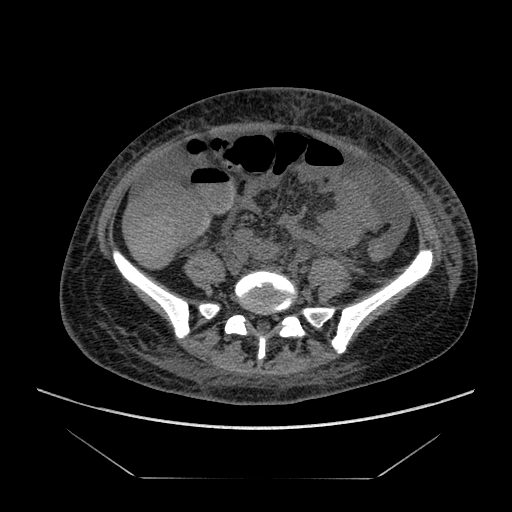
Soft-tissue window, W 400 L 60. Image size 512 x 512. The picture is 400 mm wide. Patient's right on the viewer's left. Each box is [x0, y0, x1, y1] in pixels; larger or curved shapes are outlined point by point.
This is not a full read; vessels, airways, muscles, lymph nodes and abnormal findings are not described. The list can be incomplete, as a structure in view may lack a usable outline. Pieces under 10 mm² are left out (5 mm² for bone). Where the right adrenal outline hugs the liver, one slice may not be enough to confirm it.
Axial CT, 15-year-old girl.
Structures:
Small intestine: outline 243,227 248,228 262,239 278,244 280,247 280,253 278,257 270,261 265,261 257,258 248,249 239,244 234,239 233,233 235,230; outline 262,174 269,174 278,178 280,181 276,185 268,189 258,191 253,196 255,202 261,211 259,215 250,212 242,205 241,194 244,184 249,177 259,176; outline 310,134 337,147 345,158 348,170 369,175 377,192 373,205 387,223 374,234 366,232 357,245 340,255 294,237 276,223 284,212 294,216 305,204 299,224 312,230 317,225 318,216 336,204 333,191 319,193 314,181 302,184 292,176 292,169 309,147
Large intestine: outline 264,130 291,130 306,134 308,143 298,161 281,175 264,171 235,175 237,195 229,210 213,215 205,232 165,265 154,269 141,266 131,254 122,233 122,216 128,201 156,180 172,178 183,184 193,169 213,165 186,152 183,148 186,139; [367, 237, 388, 261]
Skeleton: outline 116,253 152,283 186,303 188,312 188,331 185,335 179,337 176,334 174,325 167,312 161,305 130,281 121,272 114,258; [200, 304, 218, 317]; [225, 315, 245, 333]; outline 255,272 270,272 282,276 292,285 293,291 290,292 278,289 270,282 264,282 261,285 254,286 241,295 238,295 236,293 236,285 245,276; [258, 338, 265, 357]; [277, 299, 289, 309]; [280, 316, 303, 336]; [304, 308, 333, 326]; outline 423,251 429,251 431,253 431,264 427,272 368,313 356,326 344,350 339,352 332,344 332,341 337,334 342,311 371,297 388,286 397,279
Outer skin contour: outline 275,86 320,90 357,102 400,128 436,165 463,206 475,242 477,281 463,332 441,355 406,373 373,385 286,405 231,405 195,399 146,387 101,367 72,340 60,311 62,268 80,215 96,183 133,140 177,110 226,92